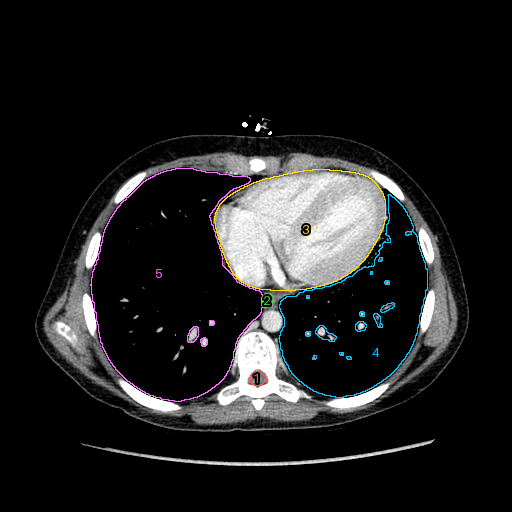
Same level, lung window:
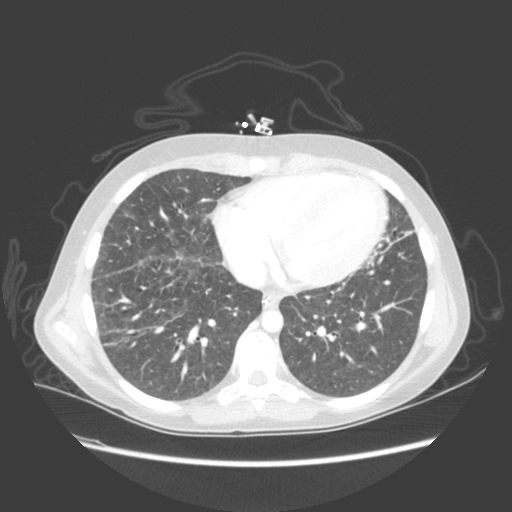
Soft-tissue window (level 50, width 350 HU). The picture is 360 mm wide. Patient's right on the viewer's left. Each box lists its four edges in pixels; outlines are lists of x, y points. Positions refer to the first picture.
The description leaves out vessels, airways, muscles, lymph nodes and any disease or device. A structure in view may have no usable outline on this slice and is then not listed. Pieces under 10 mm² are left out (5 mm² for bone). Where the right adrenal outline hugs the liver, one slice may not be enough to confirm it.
Transverse CT slice, girl, 13 years old, with intravenous and oral contrast.
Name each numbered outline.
1: spinal canal
2: esophagus
3: heart
4: left lung
5: right lung
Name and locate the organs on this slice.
Right lung at outline (175, 168) (250, 178) (248, 183) (223, 197) (209, 216) (221, 250) (222, 264) (238, 282) (262, 294) (261, 312) (237, 339) (233, 359) (224, 378) (207, 392) (181, 401) (149, 395) (115, 369) (100, 342) (90, 285) (104, 229) (116, 208) (143, 181) with a hole (194, 326) (198, 328) (198, 335) (189, 342) (187, 336); about 137.7 cm² on this slice. The heart is at outline (312, 169) (355, 172) (368, 176) (378, 185) (385, 199) (385, 220) (372, 249) (354, 270) (324, 285) (270, 290) (241, 282) (228, 266) (216, 232) (214, 216) (219, 204) (253, 182); about 82.4 cm² on this slice. The spinal canal is at left=249, top=370, right=266, bottom=385. Esophagus at left=262, top=293, right=273, bottom=307. The left lung is at outline (388, 194) (407, 212) (427, 269) (427, 289) (415, 339) (398, 367) (373, 387) (343, 397) (318, 393) (299, 381) (284, 361) (278, 338) (284, 325) (280, 301) (304, 290) (340, 282) (362, 267) (372, 266) (382, 243) (390, 241) (385, 234) (389, 219) with a hole (392, 302) (391, 308) (383, 312) (380, 310) with a hole (375, 313) (380, 317) (381, 327) (373, 316) with a hole (359, 321) (366, 326) (358, 331) (355, 325) with a hole (320, 325) (336, 337) (333, 341) (323, 339) (315, 332); about 80.8 cm² on this slice. The skeleton is at left=82, top=295, right=95, bottom=333; left=85, top=234, right=100, bottom=266; outline (141, 173) (143, 173) (144, 176) (139, 183) (125, 197) (119, 201) (116, 201) (115, 197) (118, 192) (132, 178); outline (122, 382) (129, 384) (148, 396) (169, 402) (177, 406) (177, 408) (174, 410) (165, 411) (143, 405) (128, 394) (122, 387); outline (250, 332) (261, 332) (273, 342) (276, 349) (275, 376) (279, 380) (292, 385) (299, 392) (299, 396) (294, 402) (276, 393) (270, 393) (260, 398) (264, 401) (260, 409) (256, 409) (251, 402) (256, 398) (245, 394) (224, 405) (220, 403) (218, 399) (219, 392) (223, 388) (236, 383) (240, 377) (237, 361) (238, 344) (241, 338) with a hole (256, 368) (262, 370) (268, 377) (268, 382) (259, 387) (247, 383) (248, 376); left=250, top=159, right=265, bottom=171; outline (382, 385) (385, 385) (386, 387) (376, 398) (359, 406) (349, 408) (337, 408) (330, 405) (332, 402) (338, 399) (357, 396); outline (375, 172) (391, 180) (399, 188) (403, 197) (400, 199) (387, 188) (384, 187) (373, 176); left=419, top=229, right=434, bottom=261; outline (431, 291) (434, 293) (434, 307) (429, 325) (424, 330) (422, 329) (420, 321) (426, 298). Outer skin contour at outline (247, 133) (256, 136) (270, 133) (317, 134) (359, 142) (379, 151) (402, 168) (434, 205) (459, 262) (467, 296) (468, 322) (463, 340) (446, 367) (410, 399) (369, 417) (331, 427) (178, 431) (140, 421) (95, 399) (42, 348) (36, 335) (36, 315) (74, 221) (102, 180) (124, 160) (162, 140) (195, 134).